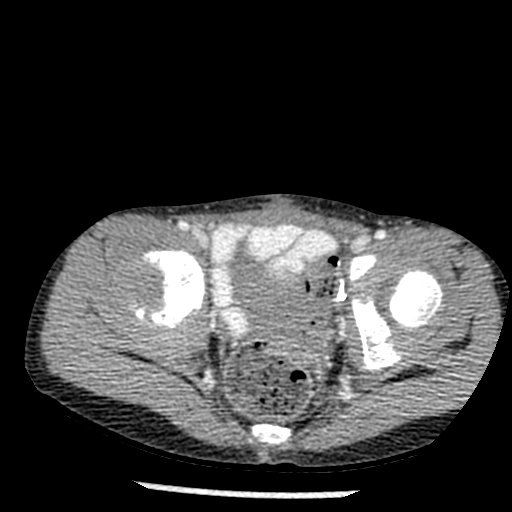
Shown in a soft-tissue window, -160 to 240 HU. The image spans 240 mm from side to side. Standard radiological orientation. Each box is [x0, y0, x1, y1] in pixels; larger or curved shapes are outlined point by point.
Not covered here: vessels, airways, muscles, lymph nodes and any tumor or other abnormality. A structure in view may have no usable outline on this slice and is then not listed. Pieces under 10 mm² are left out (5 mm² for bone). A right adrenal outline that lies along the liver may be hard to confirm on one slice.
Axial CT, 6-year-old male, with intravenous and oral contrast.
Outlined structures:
[{"structure": "small intestine", "location": ["outline 229,219 257,225 304,224 331,231 341,242 339,249 323,255 286,285 255,259 237,251 230,265 231,290 252,324 245,336 232,341 227,338 209,281 211,233 217,223"], "area": "15.4 cm²"},
{"structure": "rectum", "location": ["outline 252,337 267,337 290,346 307,357 317,371 315,394 298,414 289,419 257,421 237,411 226,396 222,377 230,348"], "area": "14.1 cm²"},
{"structure": "urinary bladder", "location": ["outline 239,255 253,262 279,285 301,296 305,311 299,323 288,329 275,329 259,323 249,314 239,302 234,290 233,268"], "area": "7.2 cm²"},
{"structure": "large intestine", "location": ["outline 333,253 341,256 341,275 332,307 332,350 329,368 327,373 322,375 311,357 300,348 274,335 251,332 258,329 288,332 300,327 308,317 308,305 306,298 296,286 296,281 304,272"], "area": "8.4 cm²"},
{"structure": "left femoral head", "location": ["[389, 269, 442, 327]"], "area": "5.0 cm²"},
{"structure": "other bones", "location": ["[139, 311, 143, 317]", "outline 151,251 184,251 194,258 203,274 204,293 200,307 198,309 194,308 174,327 159,325 151,317 153,313 162,310 165,305 162,287 164,273 157,262 152,263 148,258 145,258 145,254", "[252, 424, 290, 443]", "[350, 255, 375, 280]", "outline 354,299 359,300 362,304 367,303 369,300 372,301 375,311 385,322 390,331 385,342 392,344 391,348 399,353 396,354 400,357 396,362 378,369 369,369 365,367 366,364 364,362 362,341 360,339 361,336 356,325 352,307 352,301"]},
{"structure": "skin surface", "location": ["outline 260,194 315,196 384,214 433,222 474,243 500,269 510,286 510,299 491,355 465,402 429,442 400,455 337,467 205,461 161,451 118,435 65,408 36,384 25,358 30,313 50,267 83,231 100,219 129,208 193,204"]}]